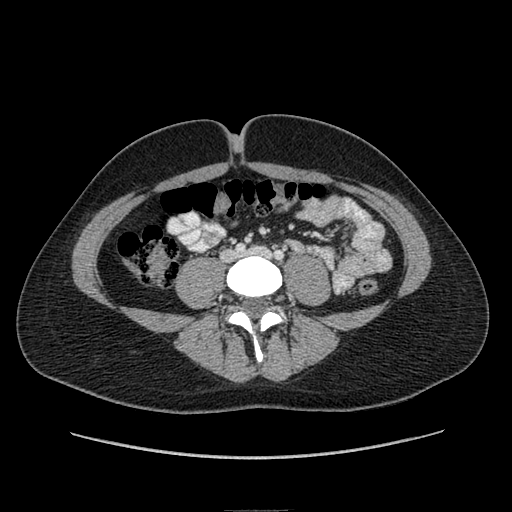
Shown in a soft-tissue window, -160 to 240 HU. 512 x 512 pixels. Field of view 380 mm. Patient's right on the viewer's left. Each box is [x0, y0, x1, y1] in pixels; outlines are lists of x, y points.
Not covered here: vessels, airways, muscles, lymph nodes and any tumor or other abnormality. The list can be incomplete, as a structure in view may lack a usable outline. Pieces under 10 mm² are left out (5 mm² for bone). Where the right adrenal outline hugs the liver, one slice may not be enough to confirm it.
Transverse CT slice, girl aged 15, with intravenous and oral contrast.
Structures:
| Label | Position |
|---|---|
| Small intestine | [167, 212, 228, 253]; outline 329,195 345,196 353,200 383,225 381,244 392,259 389,269 357,278 352,287 341,296 334,292 332,275 322,255 305,253 288,245 288,241 294,239 309,245 324,246 331,251 335,263 339,262 351,244 352,229 349,223 345,219 338,219 318,227 299,219 296,215 301,204 |
| Large intestine | outline 146,222 162,224 165,233 177,240 180,245 182,258 179,273 175,282 168,287 150,286 142,283 126,267 117,251 116,239 118,235 125,230 138,230; outline 231,178 253,181 269,178 285,182 322,183 327,192 322,197 302,199 281,213 272,212 262,218 258,218 250,207 242,204 239,218 236,220 195,208 167,212 160,204 161,194 168,189 197,181 216,182; [358, 278, 377, 295] |
| Skeleton | [227, 256, 281, 296]; outline 240,311 243,312 250,321 250,332 243,326 232,323 229,320 232,314; [254, 339, 262, 361]; [261, 311, 281, 330] |
| Outer skin contour | outline 268,114 302,116 337,126 360,137 392,161 432,204 466,249 485,290 489,313 487,334 475,359 458,374 415,397 384,407 351,412 257,407 166,415 114,405 59,385 39,374 25,358 18,342 16,315 20,294 40,250 100,169 135,140 172,124 212,120 237,130 250,120 |